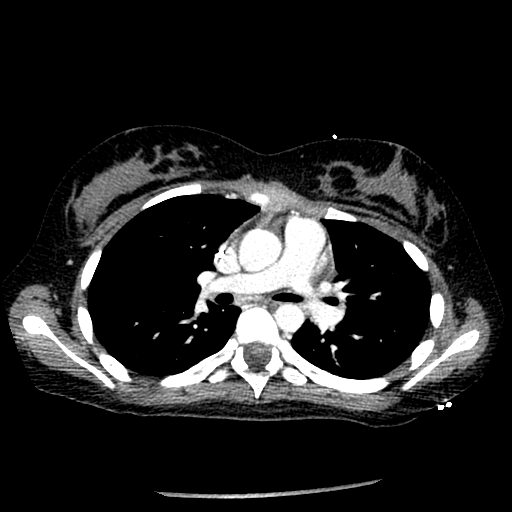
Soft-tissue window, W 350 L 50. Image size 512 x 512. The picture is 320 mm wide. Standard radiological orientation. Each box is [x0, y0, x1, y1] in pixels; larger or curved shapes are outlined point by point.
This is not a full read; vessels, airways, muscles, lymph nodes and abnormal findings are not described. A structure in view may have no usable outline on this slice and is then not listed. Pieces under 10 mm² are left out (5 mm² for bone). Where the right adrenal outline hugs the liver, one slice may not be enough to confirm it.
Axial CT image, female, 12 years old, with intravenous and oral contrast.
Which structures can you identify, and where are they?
Right breast: outline 157,141 199,146 211,155 215,167 210,171 168,181 153,180 136,191 121,195 106,206 87,236 82,238 75,235 67,226 64,214 73,181 76,178 83,180 144,144; about 23.4 cm² on this slice
Right lung: outline 179,196 218,196 256,207 252,215 220,242 209,262 196,275 195,283 199,290 192,312 176,323 196,330 198,321 210,312 209,303 218,305 216,299 221,294 230,295 231,300 226,305 234,306 239,312 233,330 216,351 204,353 164,373 144,373 117,359 98,338 88,296 102,254 119,231 145,210 with a hole 192,332 194,338 191,343 182,346 181,343; about 74.0 cm² on this slice
Spinal canal: outline 253,341 263,342 270,347 272,352 272,357 268,364 265,368 259,371 251,370 245,363 242,355 244,347
Esophagus: [246, 298, 262, 306]
Left lung: outline 329,220 364,224 394,240 420,270 429,286 427,320 417,343 401,361 382,373 342,371 336,357 339,348 333,342 328,344 333,361 331,367 307,359 292,343 294,335 306,323 316,328 321,344 326,342 328,333 337,335 338,326 346,316 349,298 356,295 345,290 352,280 350,276 338,278 340,273 336,267 334,245 325,223 with a hole 378,289 384,292 382,296 374,302 368,300 367,296 with a hole 350,332 360,333 365,338 354,340 347,335; about 46.8 cm² on this slice
Left breast: outline 394,144 405,147 406,167 447,205 448,220 443,231 425,233 383,211 336,199 320,191 316,176 324,161 338,159 355,162 381,173 392,157; about 23.3 cm² on this slice
Skeleton: outline 28,315 34,315 42,319 46,323 51,332 63,345 79,358 99,370 109,379 113,386 110,387 106,385 94,373 73,360 51,338 43,334 30,334 25,329 22,323 23,319; outline 80,307 84,308 87,311 91,321 91,342 89,342 84,337 79,326 77,314 78,309; outline 98,251 100,251 100,256 95,269 88,284 84,288 82,288 81,275 83,269 90,256 94,252; outline 102,354 109,355 120,363 126,370 127,375 130,379 128,381 122,381 114,377 100,362 99,357; outline 197,184 200,186 200,191 198,192 175,195 147,207 143,206 152,198 168,190 182,186; outline 254,307 263,308 275,322 279,338 285,340 312,365 341,378 383,379 387,383 382,388 367,393 346,392 321,385 307,375 304,383 296,384 286,379 284,370 291,368 300,374 302,372 287,361 279,349 282,365 270,374 265,367 271,359 274,346 254,340 239,342 237,346 242,348 242,356 247,365 244,371 267,376 257,397 251,385 231,364 235,356 234,349 227,360 197,383 177,387 162,385 161,382 167,377 184,372 218,353 229,340 237,341 236,329 240,315; [209, 371, 226, 382]; [251, 193, 268, 204]; [327, 208, 355, 220]; outline 404,242 413,244 422,253 427,262 427,269 421,268 414,261 405,249; outline 472,330 478,332 478,338 469,349 462,350 449,355 415,383 405,389 404,388 404,386 421,370 439,358 457,338; outline 427,340 433,341 432,350 420,365 414,369 411,369 410,368 412,364 412,353 422,342; outline 434,294 439,294 442,297 444,303 442,319 437,327 433,324 430,317 430,303 432,296
Outer skin contour: outline 158,124 202,128 266,153 330,138 368,138 399,144 419,156 446,182 462,205 501,300 501,325 479,377 445,406 399,427 369,427 339,419 240,421 149,417 108,411 41,389 32,379 17,347 1,297 1,283 31,247 52,194 72,166 114,134